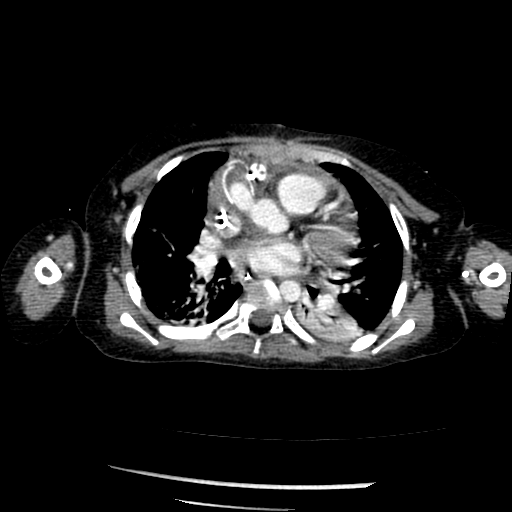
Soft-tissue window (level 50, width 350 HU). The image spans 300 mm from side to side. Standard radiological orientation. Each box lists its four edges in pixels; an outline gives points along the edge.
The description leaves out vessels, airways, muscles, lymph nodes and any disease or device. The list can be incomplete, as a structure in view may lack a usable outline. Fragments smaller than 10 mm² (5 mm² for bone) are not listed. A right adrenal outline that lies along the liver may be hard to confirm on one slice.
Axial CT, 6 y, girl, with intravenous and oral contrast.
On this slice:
Right lung: outline (209, 151) (222, 152) (226, 159) (208, 184) (207, 211) (199, 238) (189, 256) (194, 269) (192, 286) (202, 294) (216, 272) (223, 270) (241, 287) (241, 293) (223, 314) (211, 321) (205, 315) (197, 314) (163, 319) (149, 309) (138, 283) (132, 262) (134, 234) (153, 187) (181, 162). Heart: outline (289, 164) (311, 165) (324, 171) (340, 186) (351, 204) (356, 226) (353, 249) (344, 260) (326, 269) (292, 274) (236, 261) (214, 231) (212, 218) (231, 197) (275, 169). The esophagus is at left=238, top=266, right=254, bottom=284. The spinal canal is at left=252, top=309, right=271, bottom=326. Left lung at outline (328, 163) (348, 167) (370, 184) (386, 205) (401, 241) (401, 278) (387, 313) (373, 328) (360, 325) (339, 298) (353, 285) (351, 271) (358, 262) (355, 252) (359, 238) (352, 201) (345, 188) (326, 169). The bones are at outline (43, 257) (48, 257) (57, 266) (61, 273) (60, 278) (51, 284) (45, 284) (40, 282) (34, 273) (36, 264); outline (123, 313) (129, 314) (136, 324) (156, 340) (157, 343) (154, 344) (137, 329) (124, 325) (120, 321) (120, 317); outline (137, 206) (140, 207) (139, 220) (130, 237) (130, 240) (128, 241) (125, 235) (125, 228) (131, 213); outline (128, 273) (132, 274) (140, 290) (139, 305) (137, 305) (133, 301) (129, 294) (125, 280) (126, 275); outline (178, 157) (181, 158) (179, 162) (158, 178) (158, 172) (168, 162); outline (235, 302) (237, 302) (237, 310) (235, 314) (232, 317) (221, 321) (214, 330) (216, 332) (222, 326) (234, 321) (239, 316) (240, 307) (242, 304) (251, 304) (255, 307) (255, 309) (249, 313) (247, 319) (249, 331) (247, 333) (234, 333) (227, 339) (222, 339) (216, 334) (212, 339) (203, 341) (189, 337) (186, 339) (175, 339) (166, 336) (162, 332) (162, 329) (167, 326) (173, 328) (197, 328) (204, 324) (210, 324) (224, 315); left=264, top=280, right=279, bottom=300; left=271, top=315, right=282, bottom=333; outline (288, 310) (290, 311) (292, 317) (298, 325) (310, 336) (313, 340) (312, 342) (309, 342) (300, 337) (287, 325) (284, 320) (284, 316); left=351, top=334, right=376, bottom=351; outline (408, 319) (411, 319) (414, 322) (414, 327) (409, 333) (399, 335) (391, 339) (375, 353) (372, 351) (389, 339); outline (391, 205) (395, 207) (405, 224) (408, 235) (407, 248) (403, 243) (402, 238) (392, 217) (390, 208); outline (403, 282) (405, 282) (406, 284) (404, 302) (399, 312) (394, 316) (392, 314) (392, 306) (397, 291); outline (495, 262) (498, 263) (504, 269) (506, 277) (504, 281) (497, 286) (487, 286) (480, 280) (479, 275) (485, 267). The skin surface is at outline (188, 120) (271, 122) (314, 132) (355, 136) (408, 156) (459, 201) (471, 220) (510, 232) (510, 302) (498, 331) (489, 338) (465, 337) (433, 355) (353, 371) (254, 369) (193, 360) (138, 363) (103, 353) (76, 329) (65, 329) (42, 343) (21, 341) (12, 330) (1, 300) (1, 263) (16, 243) (29, 230) (47, 220) (78, 217) (100, 179) (141, 138) (163, 126).